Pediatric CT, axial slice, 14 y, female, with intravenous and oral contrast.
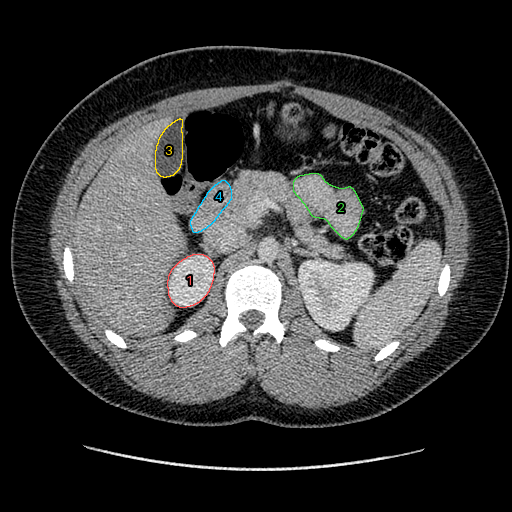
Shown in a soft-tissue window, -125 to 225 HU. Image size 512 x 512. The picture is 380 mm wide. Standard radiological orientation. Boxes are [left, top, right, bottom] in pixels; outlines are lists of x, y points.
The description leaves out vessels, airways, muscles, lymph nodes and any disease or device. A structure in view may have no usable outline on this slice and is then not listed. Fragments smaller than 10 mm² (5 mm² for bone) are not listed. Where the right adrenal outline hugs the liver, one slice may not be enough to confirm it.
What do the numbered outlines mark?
1: right kidney
2: small bowel
3: gallbladder
4: duodenum
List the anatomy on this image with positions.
[{"structure": "liver", "location": ["outline 171,116 173,118 155,139 152,167 156,183 185,244 185,251 169,269 164,282 164,293 174,315 156,333 131,336 104,324 84,293 74,263 74,218 87,186 119,143 140,126"]},
{"structure": "gallbladder", "location": ["outline 179,118 182,119 181,164 179,169 173,175 163,177 160,176 155,169 156,145 164,129"]},
{"structure": "large bowel", "location": ["outline 196,109 221,111 235,116 243,126 245,143 231,168 209,186 191,213 184,214 177,211 170,202 160,185 160,179 175,176 182,170 186,158 183,120 188,112", "outline 291,103 298,104 303,111 302,119 295,124 285,123 280,114 280,110 284,106", "outline 342,123 352,123 361,126 394,144 402,153 404,160 399,172 390,177 380,177 367,167 357,164 339,149 328,136 327,130", "outline 412,195 422,202 426,210 426,215 423,220 411,225 412,242 409,253 401,262 394,265 383,265 373,261 361,250 358,243 359,239 366,234 392,229 397,222 397,209"]},
{"structure": "right kidney", "location": ["outline 192,254 203,254 212,261 214,266 213,280 209,291 199,302 190,306 179,307 171,301 168,295 168,275 171,269 179,261"]},
{"structure": "duodenum", "location": ["outline 221,180 225,180 229,184 231,189 231,199 210,225 201,231 193,232 190,225 190,220 192,216 207,192"]},
{"structure": "pancreas", "location": ["outline 244,170 261,170 281,174 302,207 314,233 325,240 342,246 347,254 337,259 318,253 301,243 294,233 285,207 260,191 252,196 239,223 228,219 226,215 234,197 236,182"]},
{"structure": "vertebral canal", "location": ["outline 250,310 258,311 262,315 261,321 254,327 247,327 241,321 241,316 245,312"]},
{"structure": "stomach", "location": ["outline 280,126 298,129 303,128 307,132 307,136 300,141 284,139 276,134 276,130"]},
{"structure": "small bowel", "location": ["outline 309,173 320,174 326,182 333,186 339,188 350,186 355,191 363,210 356,230 347,239 341,237 325,219 312,216 293,191 294,179 299,175"]},
{"structure": "left kidney", "location": ["outline 309,258 328,260 335,264 355,261 367,264 373,270 373,281 365,302 350,323 338,332 330,332 320,326 304,304 298,268"]},
{"structure": "spleen", "location": ["outline 424,239 432,239 438,243 440,260 431,293 422,311 410,325 391,339 375,347 358,348 353,332 360,310"]},
{"structure": "bone", "location": ["outline 66,248 69,249 72,257 74,273 73,279 71,280 66,277 63,267 63,254", "outline 107,330 110,330 122,338 126,346 123,348 119,347 111,342 107,338", "[175, 330, 195, 342]", "outline 250,265 268,269 277,277 281,285 277,318 282,325 283,337 279,342 269,332 255,334 254,331 264,322 265,314 258,309 251,308 238,314 238,320 245,329 237,332 223,346 219,340 228,314 227,284 233,273", "outline 319,339 324,339 328,343 337,346 338,349 336,351 327,351 318,347 315,344 315,342", "outline 394,341 398,342 397,347 389,355 380,360 377,360 375,357 380,350", "outline 447,265 450,271 450,279 446,290 441,295 438,291 438,282 443,269"]},
{"structure": "body surface (skin)", "location": ["outline 200,46 326,50 380,62 409,75 429,89 459,119 480,150 510,227 510,273 503,297 491,326 474,348 440,377 395,408 367,421 327,429 291,429 262,421 211,427 168,423 121,409 91,393 56,361 28,324 14,289 10,244 18,194 39,148 76,104 110,78 154,56"]}]